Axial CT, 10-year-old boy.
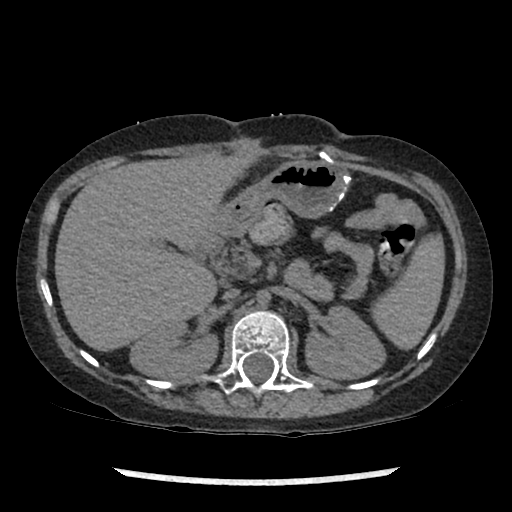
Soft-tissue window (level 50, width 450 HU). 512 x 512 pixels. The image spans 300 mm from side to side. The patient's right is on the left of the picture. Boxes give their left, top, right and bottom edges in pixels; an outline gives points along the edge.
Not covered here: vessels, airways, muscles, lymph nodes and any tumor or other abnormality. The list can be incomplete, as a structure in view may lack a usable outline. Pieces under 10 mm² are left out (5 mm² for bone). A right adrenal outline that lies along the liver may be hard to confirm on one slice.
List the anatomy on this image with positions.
Liver: outline (210, 155) (241, 155) (255, 159) (230, 186) (201, 232) (186, 249) (159, 232) (152, 239) (160, 248) (205, 267) (216, 281) (213, 298) (194, 315) (158, 325) (121, 347) (109, 350) (92, 347) (70, 324) (56, 280) (57, 242) (71, 203) (88, 183) (116, 167) (140, 161)
Right kidney: outline (176, 321) (183, 321) (187, 324) (184, 341) (186, 348) (207, 334) (216, 335) (218, 348) (212, 364) (201, 373) (175, 378) (155, 377) (134, 368) (129, 359) (133, 344) (156, 328)
Gallbladder: left=190, top=239, right=204, bottom=254
Duodenum: left=202, top=221, right=224, bottom=255
Pancreas: left=210, top=243, right=255, bottom=279
Stomach: outline (293, 160) (324, 162) (349, 173) (349, 185) (333, 208) (321, 216) (307, 218) (281, 201) (270, 198) (243, 235) (232, 237) (217, 231) (214, 218) (225, 204) (280, 165)
Spinal canal: left=243, top=354, right=273, bottom=382
Large intestine: left=249, top=200, right=296, bottom=246; left=378, top=222, right=416, bottom=278
Small intestine: outline (295, 257) (301, 257) (305, 259) (313, 272) (323, 276) (332, 284) (334, 296) (330, 301) (323, 302) (307, 297) (290, 286) (284, 280) (284, 269); outline (325, 224) (329, 224) (332, 230) (338, 231) (347, 240) (366, 244) (373, 250) (373, 262) (367, 287) (364, 293) (356, 299) (347, 299) (341, 296) (345, 287) (346, 276) (354, 270) (354, 263) (350, 256) (340, 250) (329, 253) (319, 239) (311, 236) (313, 229); outline (384, 192) (392, 192) (401, 200) (414, 200) (418, 204) (425, 218) (426, 225) (419, 228) (412, 221) (402, 220) (392, 225) (385, 225) (376, 230) (365, 230) (349, 227) (344, 224) (345, 220) (351, 215) (361, 210) (372, 208) (374, 206) (374, 198)
Left kidney: outline (332, 306) (345, 306) (351, 309) (379, 339) (385, 350) (386, 359) (378, 369) (357, 379) (342, 380) (327, 377) (309, 367) (304, 358) (306, 334) (311, 330) (329, 336) (337, 334) (328, 317) (328, 310)
Spleen: outline (431, 232) (439, 232) (443, 244) (441, 293) (431, 322) (420, 341) (415, 346) (402, 350) (379, 331) (369, 306) (403, 270) (420, 238)
Bones: left=42, top=281, right=51, bottom=304; left=80, top=351, right=97, bottom=365; left=147, top=380, right=170, bottom=388; outline (257, 312) (272, 314) (282, 321) (288, 338) (286, 369) (294, 378) (310, 383) (310, 387) (297, 387) (290, 391) (265, 389) (258, 395) (246, 386) (237, 387) (227, 393) (217, 382) (213, 382) (211, 377) (224, 373) (232, 363) (232, 342) (236, 324) (246, 316) with a hole (254, 349) (266, 357) (271, 357) (274, 361) (271, 377) (258, 388) (249, 381) (241, 366) (243, 359); left=350, top=380, right=377, bottom=389; left=418, top=335, right=434, bottom=358
Skin surface: outline (179, 114) (206, 114) (229, 120) (278, 114) (315, 116) (348, 133) (403, 140) (431, 154) (449, 169) (467, 193) (483, 226) (491, 259) (493, 290) (489, 322) (477, 351) (438, 399) (405, 419) (348, 431) (223, 435) (128, 423) (74, 393) (44, 367) (24, 334) (16, 294) (18, 245) (36, 194) (56, 169) (97, 139) (139, 122)